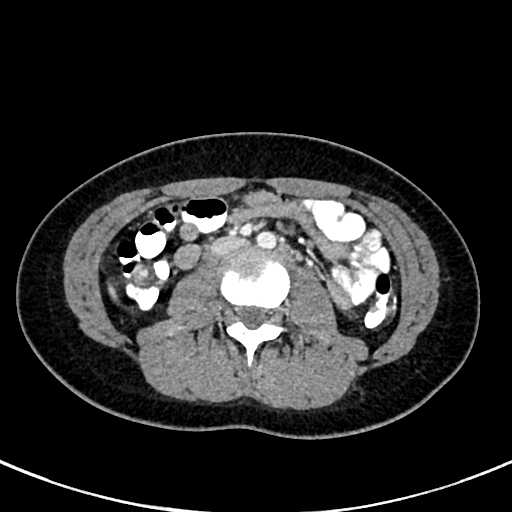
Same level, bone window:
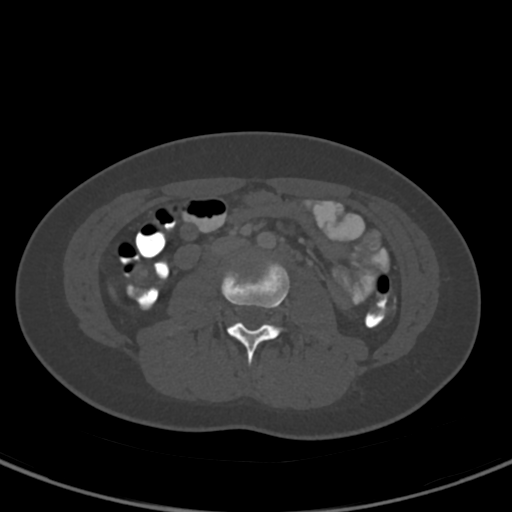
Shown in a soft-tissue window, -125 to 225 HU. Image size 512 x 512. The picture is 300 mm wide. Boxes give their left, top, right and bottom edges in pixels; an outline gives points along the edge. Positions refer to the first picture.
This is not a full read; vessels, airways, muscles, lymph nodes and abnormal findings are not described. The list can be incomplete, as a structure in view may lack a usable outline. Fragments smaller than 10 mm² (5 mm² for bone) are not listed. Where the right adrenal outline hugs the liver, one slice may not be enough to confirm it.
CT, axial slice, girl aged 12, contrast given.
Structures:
The liver is at left=106, top=281, right=118, bottom=304. Large intestine: outline (171, 201) (176, 201) (179, 209) (179, 220) (169, 257) (171, 278) (158, 303) (148, 311) (141, 312) (122, 297) (110, 269) (109, 256) (119, 237) (131, 224) (155, 207); outline (382, 273) (387, 273) (392, 278) (393, 288) (398, 303) (398, 312) (394, 320) (387, 326) (377, 330) (369, 330) (364, 325) (364, 313) (366, 306) (374, 292) (376, 277). Small intestine: outline (251, 189) (264, 189) (286, 198) (342, 202) (350, 212) (359, 214) (369, 229) (374, 227) (380, 231) (381, 243) (389, 254) (389, 271) (376, 274) (373, 289) (362, 302) (347, 310) (338, 309) (325, 283) (330, 265) (301, 227) (288, 217) (249, 218) (209, 233) (200, 233) (194, 243) (202, 248) (202, 252) (195, 265) (187, 270) (176, 267) (172, 256) (182, 242) (179, 235) (180, 202) (191, 197) (222, 197) (235, 208) (242, 194). Bones at outline (270, 261) (282, 266) (289, 280) (287, 293) (277, 306) (239, 305) (232, 303) (224, 296) (221, 287) (222, 280) (227, 272) (235, 272) (242, 278) (250, 277) (256, 279); outline (237, 322) (240, 322) (251, 330) (257, 329) (263, 324) (271, 324) (278, 327) (280, 331) (274, 338) (260, 342) (254, 350) (251, 361) (249, 362) (245, 346) (239, 340) (230, 335) (227, 331) (229, 326). Skin surface at outline (227, 132) (312, 136) (363, 152) (415, 184) (456, 227) (477, 273) (477, 332) (460, 368) (418, 408) (376, 429) (328, 439) (294, 439) (248, 429) (172, 430) (123, 419) (93, 406) (67, 388) (36, 356) (20, 326) (16, 281) (26, 246) (48, 212) (76, 187) (134, 154) (184, 138).